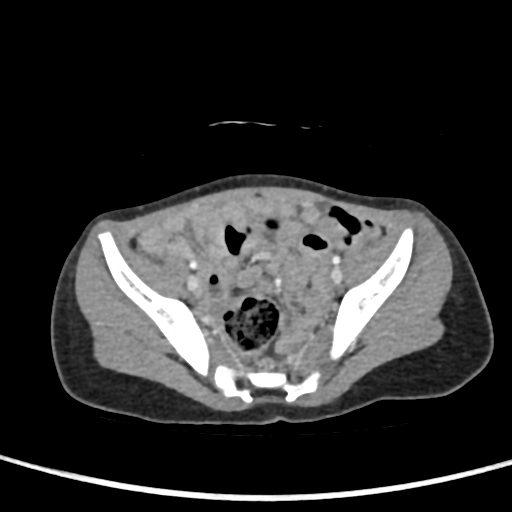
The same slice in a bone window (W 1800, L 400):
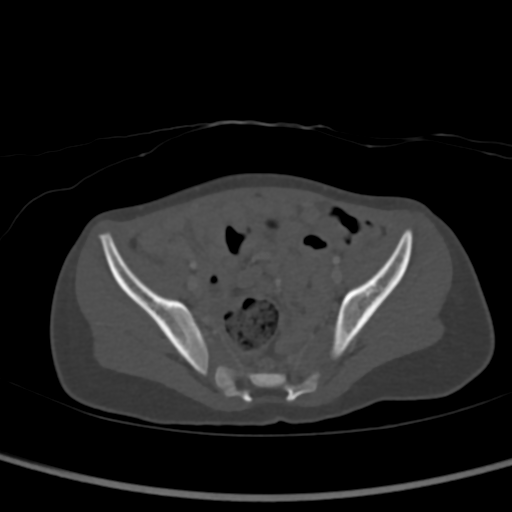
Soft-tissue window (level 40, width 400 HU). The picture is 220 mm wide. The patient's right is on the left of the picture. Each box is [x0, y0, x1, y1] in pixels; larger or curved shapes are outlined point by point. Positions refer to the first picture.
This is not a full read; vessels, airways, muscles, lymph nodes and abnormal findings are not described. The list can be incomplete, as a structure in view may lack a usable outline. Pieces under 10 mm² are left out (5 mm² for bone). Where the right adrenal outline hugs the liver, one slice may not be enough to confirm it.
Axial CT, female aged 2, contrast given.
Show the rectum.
Outline 252,295 263,296 275,302 280,310 280,322 275,336 266,349 259,355 249,356 239,353 232,346 222,330 220,317 222,310 230,301; 5.3 cm².
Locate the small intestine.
Outline 254,196 309,204 318,209 319,215 300,231 295,245 297,255 279,267 279,275 273,280 272,295 247,293 233,297 221,307 218,325 213,328 198,301 197,261 187,257 150,255 136,239 147,228 187,210 with a hole 186,222 194,225 198,238 209,246 210,253 206,258 196,256 185,242 181,228 with a hole 259,249 273,249 276,253 267,264 241,270 241,261; 20.8 cm².
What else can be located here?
Large intestine: outline 332,204 376,222 380,234 353,249 335,248 331,252 329,278 332,301 329,309 299,349 286,355 279,354 275,351 275,343 285,309 281,267 299,256 297,245 302,232; 12.5 cm²
Bones: outline 106,232 111,235 128,267 144,284 161,296 176,299 190,311 203,335 208,352 207,372 204,375 180,355 157,324 117,284 98,236; outline 219,366 223,366 232,371 232,380 235,389 240,392 246,390 252,399 251,401 246,402 239,395 227,396 224,393 224,390 216,384 215,380 216,369; outline 264,372 283,374 285,377 284,382 290,386 301,385 315,373 317,373 318,376 316,380 316,387 313,391 302,393 295,399 288,401 286,399 288,392 284,388 283,384 276,386 259,386 254,384 248,376 248,374 251,373; outline 407,229 412,232 412,247 405,273 343,352 334,358 331,354 334,327 344,296 352,288 369,279 383,265
Skin surface: outline 240,174 294,176 355,194 404,198 428,209 460,243 485,299 493,344 483,368 467,383 445,395 383,401 330,419 298,424 201,426 157,423 103,411 72,396 62,384 54,364 51,310 64,262 84,229 107,212